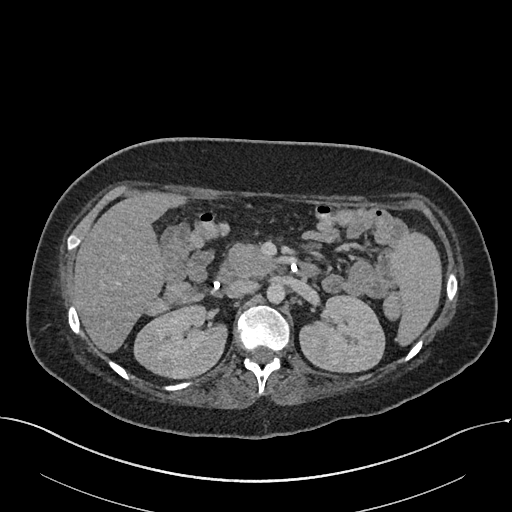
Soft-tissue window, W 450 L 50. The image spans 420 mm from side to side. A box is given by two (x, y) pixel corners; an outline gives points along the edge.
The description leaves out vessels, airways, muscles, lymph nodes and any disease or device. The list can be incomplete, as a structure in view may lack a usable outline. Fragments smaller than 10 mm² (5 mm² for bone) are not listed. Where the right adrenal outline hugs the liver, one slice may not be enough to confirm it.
Transverse CT slice, 15-year-old boy, with contrast.
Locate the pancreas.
At (217, 243)-(276, 281).
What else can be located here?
Liver: outline (149, 193) (175, 194) (186, 200) (166, 209) (151, 222) (161, 257) (163, 283) (120, 346) (106, 352) (88, 335) (76, 305) (74, 286) (78, 251) (109, 209) (124, 199)
Right kidney: outline (190, 305) (200, 305) (205, 309) (205, 318) (197, 327) (199, 330) (203, 331) (217, 324) (223, 324) (226, 328) (224, 349) (217, 362) (206, 372) (188, 379) (164, 377) (143, 366) (134, 355) (134, 343) (140, 330) (155, 318)
Large intestine: outline (184, 281) (193, 284) (208, 284) (208, 295) (194, 303) (182, 305) (155, 315) (146, 315) (144, 313) (148, 306) (164, 293) (168, 284) (180, 283); outline (203, 212) (210, 212) (213, 214) (214, 225) (202, 233) (204, 237) (204, 244) (201, 247) (196, 247) (191, 242) (189, 236) (195, 226) (194, 221) (198, 215); outline (321, 204) (325, 204) (334, 209) (338, 207) (379, 208) (386, 211) (391, 217) (387, 220) (379, 221) (369, 217) (360, 216) (346, 226) (318, 230) (316, 226) (318, 218) (316, 216) (315, 210) (316, 207); (383, 290)-(401, 320)
Small intestine: (160, 222)-(215, 283); (204, 221)-(230, 241); (290, 260)-(320, 276); (301, 229)-(341, 243); outline (395, 216) (405, 222) (409, 229) (395, 244) (389, 259) (389, 269) (397, 287) (390, 290) (381, 299) (374, 299) (367, 295) (360, 297) (345, 291) (327, 292) (322, 286) (322, 280) (325, 277) (335, 274) (346, 278) (351, 266) (358, 260) (367, 262) (375, 268) (378, 264) (378, 254) (386, 247) (375, 241) (376, 230) (373, 227) (365, 229) (359, 237) (347, 237) (346, 231) (351, 224) (361, 217) (384, 223)
Duodenum: (210, 280)-(227, 297)
Spinal canal: (252, 347)-(273, 363)
Left kidney: outline (339, 295) (353, 296) (366, 303) (376, 315) (384, 333) (384, 349) (380, 360) (363, 371) (342, 373) (320, 368) (307, 359) (300, 347) (301, 328) (319, 320) (326, 301)
Spleen: outline (412, 232) (427, 236) (437, 251) (441, 264) (440, 295) (437, 308) (422, 331) (409, 344) (401, 345) (397, 335) (403, 315) (403, 304) (400, 288) (391, 270) (391, 262) (400, 240)
Bones: (68, 236)-(79, 248); (68, 307)-(79, 332); (110, 362)-(127, 378); (166, 383)-(187, 389); (238, 306)-(288, 350); outline (247, 358) (251, 362) (257, 364) (261, 370) (263, 370) (267, 364) (271, 363) (274, 358) (277, 358) (279, 360) (279, 367) (269, 374) (265, 380) (263, 390) (261, 392) (259, 391) (258, 380) (255, 374) (250, 369) (248, 369) (244, 363) (244, 361); (406, 341)-(421, 359); (447, 275)-(456, 299)
Skin surface: outline (181, 136) (352, 144) (397, 154) (434, 172) (459, 195) (473, 215) (491, 261) (497, 292) (497, 317) (493, 334) (483, 352) (450, 379) (381, 413) (338, 419) (307, 431) (263, 439) (164, 433) (131, 425) (89, 403) (38, 362) (28, 340) (28, 285) (42, 231) (66, 189) (97, 162) (141, 142)